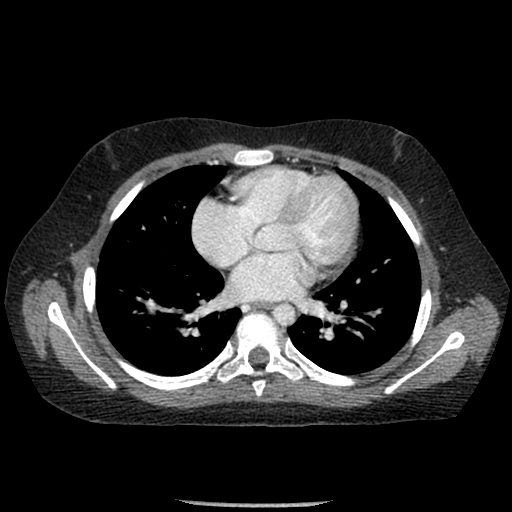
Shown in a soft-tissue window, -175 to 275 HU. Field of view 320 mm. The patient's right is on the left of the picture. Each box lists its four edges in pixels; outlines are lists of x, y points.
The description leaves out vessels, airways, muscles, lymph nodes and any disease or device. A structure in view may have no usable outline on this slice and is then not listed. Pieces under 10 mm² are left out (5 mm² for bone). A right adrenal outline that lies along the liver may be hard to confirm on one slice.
CT, axial slice, 11-year-old boy, IV contrast given.
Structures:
[{"structure": "right lung", "location": ["outline (189, 166) (225, 168) (221, 178) (197, 202) (189, 224) (193, 248) (208, 266) (220, 274) (223, 286) (213, 296) (204, 297) (197, 291) (197, 303) (191, 308) (163, 305) (139, 284) (137, 286) (145, 296) (116, 288) (141, 305) (133, 309) (132, 314) (150, 318) (174, 314) (178, 323) (172, 329) (182, 338) (199, 338) (202, 330) (198, 323) (203, 318) (214, 314) (217, 323) (230, 310) (235, 308) (240, 312) (221, 350) (200, 367) (177, 375) (143, 369) (117, 349) (100, 319) (96, 286) (100, 255) (116, 221) (141, 192) (161, 178) with a hole (178, 200) (187, 207) (184, 210) (179, 204) (173, 207)"]},
{"structure": "heart", "location": ["outline (265, 164) (305, 164) (325, 168) (341, 176) (355, 195) (359, 225) (351, 255) (335, 276) (311, 292) (267, 298) (238, 289) (205, 261) (193, 240) (193, 218) (207, 193) (226, 177)"]},
{"structure": "vertebral canal", "location": ["left=250, top=349, right=268, bottom=364"]},
{"structure": "esophagus", "location": ["left=252, top=302, right=273, bottom=311"]},
{"structure": "left lung", "location": ["outline (344, 173) (378, 194) (391, 209) (411, 242) (419, 267) (419, 303) (407, 338) (385, 361) (355, 373) (339, 373) (322, 367) (294, 344) (288, 332) (300, 318) (304, 317) (307, 322) (316, 318) (321, 323) (317, 329) (319, 340) (330, 342) (336, 336) (336, 329) (342, 328) (363, 342) (366, 337) (350, 322) (358, 322) (376, 332) (367, 318) (376, 318) (384, 312) (383, 305) (362, 311) (350, 308) (350, 299) (341, 296) (337, 305) (332, 307) (330, 301) (317, 296) (358, 258) (366, 242) (365, 222) (360, 214) (362, 200) (343, 177) with a hole (380, 257) (393, 259) (384, 266) (379, 260)"]},
{"structure": "bone", "location": ["outline (53, 302) (57, 303) (59, 306) (66, 325) (78, 346) (87, 358) (112, 380) (115, 385) (114, 387) (110, 387) (104, 379) (92, 368) (81, 355) (67, 333) (49, 318) (48, 308) (50, 304)", "left=83, top=268, right=95, bottom=310", "outline (138, 184) (141, 184) (141, 187) (137, 193) (124, 210) (118, 216) (112, 219) (111, 217) (114, 209) (127, 193)", "outline (228, 343) (232, 348) (231, 355) (223, 360) (205, 381) (187, 387) (169, 390) (153, 387) (129, 374) (122, 366) (123, 364) (126, 364) (148, 374) (163, 377) (184, 376) (191, 374) (211, 363) (222, 352)", "outline (251, 314) (261, 314) (272, 322) (279, 353) (287, 361) (298, 368) (300, 367) (297, 361) (286, 354) (285, 348) (288, 339) (295, 349) (311, 362) (328, 372) (346, 377) (351, 383) (347, 385) (323, 383) (313, 379) (303, 369) (302, 375) (298, 379) (291, 379) (279, 371) (268, 371) (266, 367) (269, 363) (269, 352) (259, 344) (253, 347) (247, 356) (247, 361) (252, 368) (250, 373) (240, 373) (226, 381) (219, 379) (218, 369) (231, 362) (238, 354) (238, 327) (244, 317)", "left=234, top=150, right=271, bottom=165", "left=253, top=380, right=264, bottom=395", "outline (456, 331) (464, 337) (464, 340) (459, 347) (445, 350) (419, 371) (400, 383) (390, 392) (386, 392) (386, 389) (388, 387) (395, 384) (404, 376) (409, 374) (430, 359) (444, 344) (448, 336)", "outline (391, 199) (397, 203) (410, 219) (420, 238) (417, 242) (412, 239) (400, 221) (390, 203)", "outline (426, 292) (428, 292) (431, 297) (429, 316) (423, 333) (420, 338) (414, 343) (413, 339) (416, 319) (418, 316) (422, 298)"]},
{"structure": "body surface (skin)", "location": ["outline (176, 116) (254, 126) (331, 118) (364, 120) (391, 126) (410, 135) (431, 154) (510, 289) (489, 359) (474, 388) (454, 414) (442, 419) (376, 425) (117, 425) (76, 417) (57, 408) (42, 395) (22, 359) (4, 303) (12, 257) (23, 237) (91, 146) (124, 126)"]}]